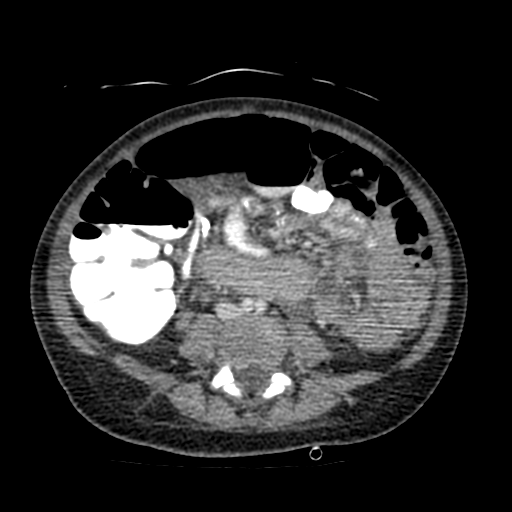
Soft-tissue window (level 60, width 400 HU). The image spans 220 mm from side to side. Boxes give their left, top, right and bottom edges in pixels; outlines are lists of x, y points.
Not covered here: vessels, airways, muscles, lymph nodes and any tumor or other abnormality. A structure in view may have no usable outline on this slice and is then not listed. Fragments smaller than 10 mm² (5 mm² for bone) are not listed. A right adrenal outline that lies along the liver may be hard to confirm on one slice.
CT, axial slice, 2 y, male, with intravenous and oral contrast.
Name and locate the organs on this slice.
Large intestine: outline (244, 110) (280, 114) (308, 124) (311, 160) (304, 180) (294, 190) (277, 198) (265, 198) (240, 186) (220, 188) (202, 210) (197, 247) (186, 280) (180, 278) (180, 266) (194, 227) (184, 238) (167, 238) (160, 244) (159, 255) (173, 269) (176, 306) (169, 320) (143, 343) (121, 345) (111, 342) (88, 319) (70, 288) (70, 232) (85, 196) (118, 159) (144, 140) (190, 120); outline (235, 202) (243, 210) (248, 233) (269, 246) (273, 257) (294, 254) (306, 258) (315, 266) (317, 280) (307, 300) (283, 303) (262, 297) (233, 295) (210, 285) (200, 276) (196, 269) (196, 256) (212, 244) (225, 244) (222, 238) (224, 220) (229, 207)
Small intestine: left=163, top=243, right=181, bottom=259; outline (316, 128) (353, 140) (383, 159) (395, 172) (425, 220) (435, 270) (433, 296) (420, 332) (404, 346) (387, 349) (356, 347) (316, 323) (312, 299) (335, 286) (334, 256) (338, 247) (318, 228) (307, 227) (283, 239) (266, 242) (250, 231) (246, 210) (235, 199) (212, 216) (207, 240) (204, 245) (200, 242) (204, 211) (224, 188) (239, 188) (269, 202) (296, 192) (312, 168) (310, 136)
Right kidney: left=175, top=310, right=193, bottom=330
Bones: left=212, top=365, right=239, bottom=395; left=263, top=373, right=290, bottom=397
Skin surface: outline (220, 98) (293, 102) (356, 124) (390, 147) (425, 180) (454, 226) (467, 276) (466, 312) (457, 347) (441, 380) (422, 406) (383, 435) (354, 444) (248, 458) (203, 459) (175, 455) (129, 443) (96, 427) (72, 404) (50, 365) (33, 319) (30, 276) (38, 241) (55, 206) (77, 177) (135, 126) (179, 106)